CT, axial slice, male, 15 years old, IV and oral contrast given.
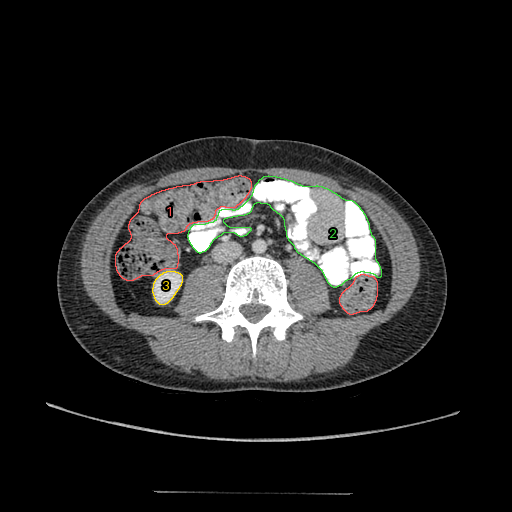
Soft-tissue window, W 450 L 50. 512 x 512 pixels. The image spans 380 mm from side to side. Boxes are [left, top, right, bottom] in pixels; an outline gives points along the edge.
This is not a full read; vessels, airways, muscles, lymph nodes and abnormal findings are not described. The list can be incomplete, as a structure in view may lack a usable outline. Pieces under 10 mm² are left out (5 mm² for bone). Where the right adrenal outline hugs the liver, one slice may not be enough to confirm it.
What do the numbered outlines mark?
1: large intestine
2: small intestine
3: right kidney
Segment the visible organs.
- Large intestine: outline 238,175 251,181 248,194 239,204 235,207 221,206 212,219 190,223 184,231 166,235 177,248 176,268 165,268 133,280 119,275 115,254 130,239 129,221 144,198 176,186; [339, 274, 377, 314]
- Right kidney: [152, 271, 182, 304]
- Small intestine: outline 268,175 303,186 322,186 354,201 365,214 375,239 375,258 381,276 361,271 341,285 331,286 322,271 298,253 288,240 283,218 268,204 259,202 249,213 223,220 230,227 250,227 246,235 224,232 205,251 197,252 187,237 190,227 212,222 221,209 237,209 250,197 258,180
- Bones: outline 256,256 268,258 280,265 286,280 287,302 302,317 285,329 282,340 276,338 273,327 262,328 256,340 254,354 250,335 245,327 235,326 233,337 228,342 223,339 222,329 215,321 196,321 196,317 221,305 230,270 243,259 with a hole 253,299 271,308 257,323 250,323 238,309 241,304
- Skin surface: outline 214,136 291,140 331,150 373,172 413,208 439,247 446,278 441,319 419,351 381,375 344,387 309,393 246,390 185,394 184,391 149,385 121,375 82,347 66,323 58,297 60,254 74,221 104,187 130,168 178,144